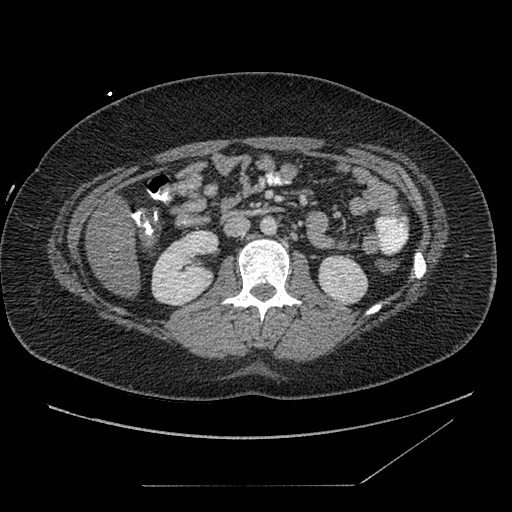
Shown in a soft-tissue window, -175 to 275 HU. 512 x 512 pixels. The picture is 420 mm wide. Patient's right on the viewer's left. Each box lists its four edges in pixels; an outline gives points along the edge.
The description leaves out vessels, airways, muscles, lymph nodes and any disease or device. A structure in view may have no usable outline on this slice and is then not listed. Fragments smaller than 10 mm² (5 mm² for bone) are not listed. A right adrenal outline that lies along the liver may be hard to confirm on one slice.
Transverse CT slice, 16-year-old male, IV and oral contrast given.
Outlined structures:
Spinal canal: left=252, top=283, right=274, bottom=300
Liver: outline (107, 191) (115, 191) (121, 195) (131, 214) (140, 288) (130, 297) (118, 295) (104, 286) (92, 271) (87, 257) (87, 221) (99, 197)
Duodenum: left=244, top=206, right=285, bottom=215
Small intestine: outline (215, 153) (225, 156) (251, 155) (253, 170) (258, 167) (257, 156) (265, 156) (275, 163) (294, 160) (298, 166) (290, 183) (262, 189) (227, 211) (216, 213) (213, 209) (199, 226) (177, 227) (169, 208) (162, 201) (146, 194) (146, 182) (153, 176) (203, 162) (208, 167) (207, 182) (218, 187) (224, 195) (233, 194) (241, 185) (240, 172) (235, 167) (227, 174) (221, 173) (211, 159); outline (345, 166) (361, 166) (394, 190) (408, 219) (407, 238) (399, 250) (376, 254) (326, 251) (317, 248) (310, 239) (305, 217) (313, 208) (318, 208) (324, 213) (333, 235) (340, 241) (356, 240) (374, 229) (377, 216) (375, 209) (363, 215) (355, 215) (347, 206) (353, 198) (362, 193) (363, 189) (350, 173) (345, 172)
Large intestine: left=132, top=202, right=163, bottom=247; left=374, top=257, right=399, bottom=276
Right kidney: outline (193, 230) (206, 230) (217, 236) (215, 251) (209, 253) (203, 261) (212, 271) (213, 277) (209, 284) (187, 303) (179, 305) (162, 303) (154, 297) (151, 289) (154, 266) (170, 245)
Left kidney: left=318, top=256, right=367, bottom=303
Bones: outline (256, 240) (271, 240) (284, 249) (289, 259) (284, 288) (297, 301) (292, 304) (270, 306) (263, 316) (260, 315) (255, 305) (242, 306) (225, 301) (228, 298) (235, 297) (241, 291) (242, 275) (238, 259) (242, 250) with a hole (261, 282) (271, 284) (276, 290) (276, 293) (265, 302) (258, 300) (250, 293) (251, 288); left=369, top=305, right=379, bottom=312; left=414, top=254, right=425, bottom=276
Skin surface: outline (228, 72) (287, 72) (342, 84) (410, 114) (457, 151) (475, 176) (485, 198) (497, 258) (495, 288) (489, 308) (480, 327) (463, 347) (431, 367) (358, 393) (306, 401) (242, 395) (206, 403) (186, 403) (133, 395) (89, 381) (40, 361) (20, 343) (10, 325) (1, 291) (1, 229) (16, 192) (42, 157) (63, 134) (113, 98) (166, 82)